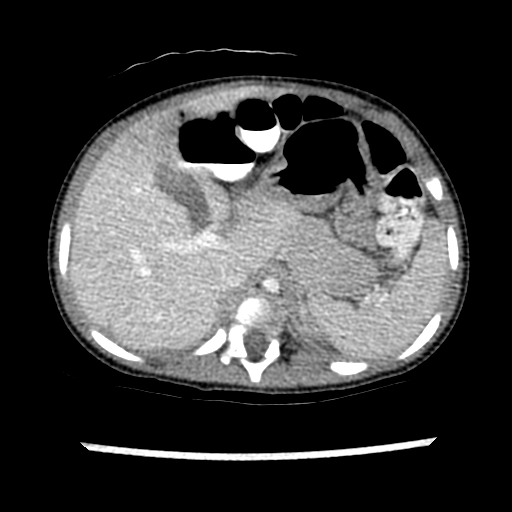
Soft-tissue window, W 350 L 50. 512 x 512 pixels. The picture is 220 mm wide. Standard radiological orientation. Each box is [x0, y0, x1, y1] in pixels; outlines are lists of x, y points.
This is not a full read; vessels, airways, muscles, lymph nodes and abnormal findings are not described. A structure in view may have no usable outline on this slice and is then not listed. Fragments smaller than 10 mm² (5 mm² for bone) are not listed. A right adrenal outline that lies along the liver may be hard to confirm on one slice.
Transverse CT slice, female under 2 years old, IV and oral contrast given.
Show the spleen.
Outline 434,217 440,219 443,229 446,275 432,318 415,342 400,355 358,358 343,354 314,317 306,291 313,290 354,306 384,301 416,256 424,228; 16.0 cm².
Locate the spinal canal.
Outline 252,329 261,330 265,333 268,339 268,347 266,351 258,356 250,355 246,352 244,348 244,336 247,332.
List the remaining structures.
Liver: outline 249,86 280,87 287,91 244,97 183,117 175,129 175,148 181,166 168,160 156,161 153,183 166,198 188,214 190,226 198,231 209,225 209,213 204,191 191,174 210,178 234,194 250,189 260,190 276,203 297,211 296,228 260,264 232,266 221,274 215,313 192,344 184,347 141,347 111,336 89,318 72,285 73,223 85,185 108,150 144,119 202,96; 57.6 cm²
Gallbladder: outline 160,162 175,164 190,176 199,188 208,213 209,222 204,229 200,230 192,227 188,211 157,188 154,180 154,173 156,166; 3.6 cm²
Stomach: outline 348,116 355,120 363,137 378,194 375,208 356,214 335,210 315,214 263,193 260,188 262,174 291,131 314,119; outline 361,262 368,262 374,265 377,269 378,277 371,284 357,294 332,293 330,291 331,284 339,278 346,270 351,268 356,263; 18.1 cm²
Pancreas: outline 306,217 322,221 338,242 344,246 358,249 362,255 360,261 348,267 329,286 323,288 301,283 281,257 283,246; 6.6 cm²
Small intestine: outline 283,93 323,93 386,128 410,157 425,193 426,205 420,209 400,211 379,208 377,179 361,129 355,119 341,115 315,117 295,126 273,150 265,169 238,192 188,170 181,163 176,142 179,120 190,114 215,110 242,97; 23.8 cm²
Large intestine: outline 407,208 418,209 422,212 425,217 425,227 414,252 408,259 401,260 394,250 383,249 377,243 375,223 379,218 386,214; 3.6 cm²
Bones: [59, 225, 70, 273]; outline 94,331 98,332 126,352 136,356 139,359 126,359 108,351 95,340 92,335; [197, 329, 225, 354]; [221, 326, 246, 363]; [236, 299, 258, 323]; outline 274,340 278,343 278,355 263,369 260,374 259,380 256,382 252,381 249,372 241,361 245,360 247,362 255,364 262,362 266,359 265,353 270,344; [331, 362, 365, 374]; outline 436,315 439,316 438,326 430,338 422,346 409,355 405,357 400,357 413,344 430,320; [426, 178, 441, 199]; [447, 228, 458, 268]
Skin surface: outline 242,74 333,82 378,96 413,123 449,175 467,230 467,289 449,334 414,369 369,385 311,395 200,391 117,371 87,351 66,326 50,287 46,248 54,203 77,154 101,126 151,94 196,80